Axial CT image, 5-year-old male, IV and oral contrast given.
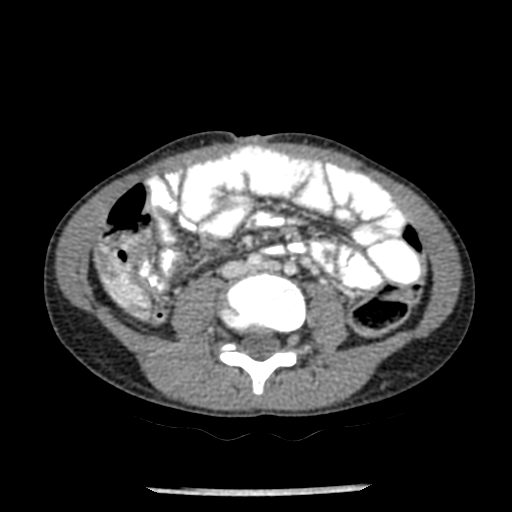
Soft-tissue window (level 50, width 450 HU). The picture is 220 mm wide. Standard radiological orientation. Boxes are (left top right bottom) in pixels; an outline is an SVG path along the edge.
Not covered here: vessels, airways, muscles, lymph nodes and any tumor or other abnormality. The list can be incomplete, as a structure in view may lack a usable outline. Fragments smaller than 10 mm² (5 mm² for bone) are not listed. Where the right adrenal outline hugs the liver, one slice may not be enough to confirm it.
On this slice:
- Small intestine: outline M243 144L263 146L294 159L325 160L373 177L405 218L399 229V240L419 258L420 272L416 280L408 283L385 279L377 289H351L307 255L262 254L261 248L328 237L362 251L337 224L285 199L262 198L253 207L299 217L309 226L256 231L237 229L230 240L223 241L188 231L172 213L170 223L177 247L169 292L170 308L165 322L156 325L152 321L156 300L140 268L157 248L161 233L160 212L147 178L218 158Z; 42.4 cm²
- Large intestine: outline M138 180H143L149 188L158 214L155 245L138 263L141 277L153 298L148 321L133 318L115 304L100 283L91 262L94 235L108 206L125 187Z; outline M406 223L416 227L425 245L426 278L421 295L406 319L391 333L377 338L356 333L346 320V312L351 305L366 296L377 294L387 284L412 285L422 275L423 263L420 254L401 237Z; 18.2 cm²
- Bones: outline M226 344H233L235 346V349L233 350L234 351L243 353L256 361L262 362L278 352H293L296 356V361L290 366H278L275 368L264 381L261 393L256 394L253 391V382L250 375L241 366L229 365L220 359V354L223 351L222 347Z; outline M261 274L285 278L299 290L303 297L305 317L297 328L280 331L254 323L238 328L231 326L224 319L225 310L234 315L238 314L228 301L229 290L241 280Z
- Skin surface: outline M208 131L305 133L324 137L363 154L423 191L459 234L474 278L471 318L461 342L447 361L429 377L395 396L346 411L305 417H215L165 407L131 395L101 379L73 356L54 330L44 294L46 253L56 227L70 208L102 181L169 142Z